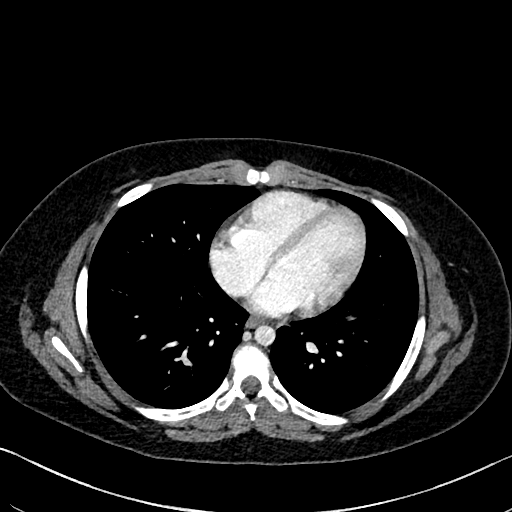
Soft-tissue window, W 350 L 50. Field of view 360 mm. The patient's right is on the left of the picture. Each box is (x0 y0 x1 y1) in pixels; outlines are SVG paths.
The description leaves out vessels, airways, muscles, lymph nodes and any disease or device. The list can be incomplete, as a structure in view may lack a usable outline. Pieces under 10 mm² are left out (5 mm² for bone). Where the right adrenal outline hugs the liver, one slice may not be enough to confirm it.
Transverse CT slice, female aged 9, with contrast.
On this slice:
- Vertebral canal: (241 376 260 393)
- Right lung: outline M175 184L248 186L257 191V195L220 223L207 252L205 270L221 290L247 313L241 337L231 352L229 366L221 382L206 397L183 407H161L137 399L106 368L88 324V277L94 251L116 213L159 188Z with a hole M142 333H146L148 336L137 342L136 340Z with a hole M172 339H176L180 344L173 348H166L162 352L158 351Z with a hole M186 345L190 347L188 356L194 363L193 375L187 366L173 361Z
- Left lung: outline M330 190L368 202L397 229L411 253L417 281L415 324L395 372L372 397L336 413L319 411L299 401L282 384L270 360L279 328H290L297 322L321 316L348 294L360 275L368 247L366 224L355 209L324 193Z with a hole M348 309L358 318L346 323L343 317Z with a hole M307 339L317 345L319 354H309L305 350L303 343Z with a hole M310 361L314 363L312 370L307 368Z
- Heart: outline M275 190H294L337 202L354 212L364 226L363 259L355 279L333 304L309 317L276 320L248 311L221 287L210 266V247L221 225L240 209Z
- Esophagus: (246 316 266 327)
- Bone: outline M53 337H56L61 341L78 363L81 368V371H79L73 363L54 346L52 343Z; (76 268 87 334); outline M146 184H149L150 187L145 193L123 205H118V202L121 198L130 190Z; outline M225 379L228 383L227 389L221 392L216 397L213 405L209 409L190 417L180 420L162 421L150 418L138 409L143 408L177 410L192 406L211 396L221 386Z; outline M245 346L256 348L266 358L268 362V384L284 400L287 405L285 409L279 411L264 395L258 396V392L262 388V385L259 379L252 374L247 375L240 383V389L244 394L242 398L235 396L229 405L222 410L216 407L218 400L222 398L233 385V377L236 371L234 358Z; (245 404 256 419); (247 170 269 183); outline M275 376L284 390L291 397L304 406L323 414H328L341 418L345 421L339 424L332 425L320 424L294 412L286 395L274 385L273 380Z; outline M373 200L382 202L393 209L405 224L407 234H404L382 212L373 202Z; outline M422 318L424 321V334L415 360L401 383L392 393L385 398L384 397L390 389L394 377L410 346L416 326Z
- Body surface (skin): outline M182 138H268L366 154L418 174L453 200L490 243L510 288V360L481 405L452 428L386 453L331 463L256 465L179 461L136 453L62 425L26 407L2 390L1 245L49 192L86 164L129 146Z